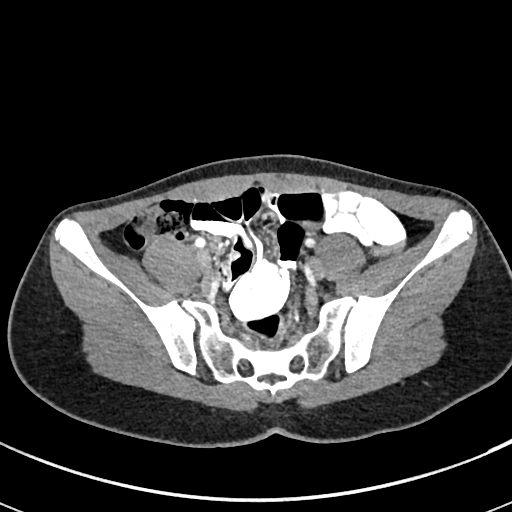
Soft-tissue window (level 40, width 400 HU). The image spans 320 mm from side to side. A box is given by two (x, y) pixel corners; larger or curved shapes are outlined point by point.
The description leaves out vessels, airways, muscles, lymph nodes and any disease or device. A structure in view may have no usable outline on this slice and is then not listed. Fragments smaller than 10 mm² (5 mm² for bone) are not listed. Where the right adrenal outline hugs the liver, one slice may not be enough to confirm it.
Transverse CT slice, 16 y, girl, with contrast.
Anatomy:
Large bowel: outline (168, 198) (188, 200) (193, 203) (189, 221) (185, 228) (185, 239) (174, 241) (163, 237) (139, 252) (132, 251) (124, 243) (122, 237) (124, 226) (128, 220) (145, 206); outline (276, 312) (280, 313) (284, 318) (283, 332) (282, 333) (277, 331) (271, 338) (260, 337) (247, 329) (243, 324) (246, 321) (257, 320); outline (402, 240) (405, 240) (406, 243) (405, 249) (400, 253) (383, 257) (375, 257) (370, 252) (370, 248) (373, 245) (388, 246); area 14.5 cm². The small bowel is at outline (250, 186) (264, 186) (278, 193) (358, 192) (389, 209) (406, 234) (386, 245) (373, 243) (366, 247) (350, 233) (326, 234) (320, 226) (308, 230) (303, 237) (296, 270) (289, 275) (290, 287) (284, 304) (277, 311) (255, 319) (233, 318) (216, 303) (221, 284) (218, 265) (230, 256) (232, 242) (224, 235) (194, 230) (190, 218) (197, 201) (229, 198) with a hole (264, 207) (273, 209) (280, 220) (276, 229) (280, 256) (275, 263) (262, 256) (262, 244) (249, 227) (250, 221); area 52.1 cm². Rectum: (264, 333)-(282, 348). Bone at outline (64, 219) (74, 221) (80, 226) (102, 264) (141, 302) (148, 306) (159, 307) (175, 300) (193, 319) (192, 339) (196, 358) (194, 374) (173, 364) (154, 325) (127, 292) (88, 267) (56, 239) (56, 228); outline (460, 210) (471, 218) (472, 230) (466, 233) (469, 237) (422, 266) (403, 284) (385, 311) (369, 358) (361, 367) (348, 372) (345, 366) (344, 337) (351, 306) (339, 330) (339, 349) (317, 379) (299, 379) (273, 394) (267, 388) (255, 389) (242, 379) (225, 383) (215, 377) (200, 345) (200, 323) (184, 307) (185, 300) (209, 304) (215, 310) (221, 332) (248, 350) (275, 352) (287, 349) (316, 330) (320, 311) (326, 303) (346, 296) (356, 302) (361, 295) (379, 297) (396, 288) (427, 255) (449, 215) with a hole (296, 354) (301, 354) (305, 362) (299, 375) (288, 370) (288, 363) with a hole (241, 357) (247, 358) (254, 366) (252, 376) (242, 378) (237, 373) (235, 365) with a hole (272, 371) (285, 375) (287, 379) (272, 386) (256, 380) (259, 375). Body surface (skin) at outline (265, 154) (295, 154) (338, 162) (442, 188) (465, 199) (482, 217) (510, 261) (510, 371) (432, 419) (408, 429) (342, 443) (315, 443) (275, 435) (244, 445) (211, 449) (154, 443) (92, 427) (56, 410) (24, 384) (14, 369) (8, 350) (10, 308) (42, 235) (61, 212) (76, 204) (129, 192) (201, 164).